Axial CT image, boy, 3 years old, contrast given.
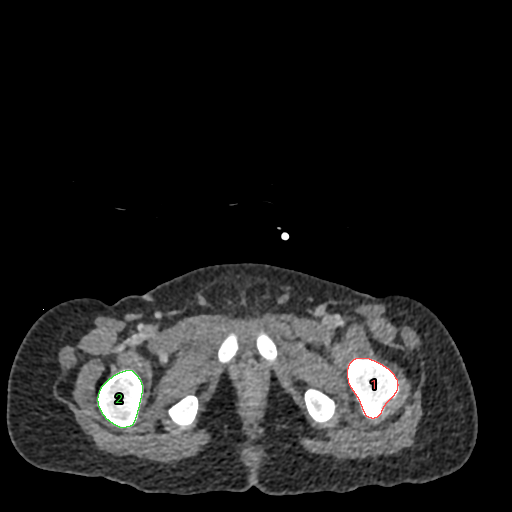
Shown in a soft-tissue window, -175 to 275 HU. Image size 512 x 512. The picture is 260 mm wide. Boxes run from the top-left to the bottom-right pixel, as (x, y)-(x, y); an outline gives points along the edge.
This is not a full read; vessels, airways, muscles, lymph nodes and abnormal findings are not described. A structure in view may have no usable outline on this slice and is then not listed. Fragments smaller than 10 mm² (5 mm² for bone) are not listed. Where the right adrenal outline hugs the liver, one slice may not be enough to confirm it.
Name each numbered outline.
1: left proximal femur
2: right proximal femur
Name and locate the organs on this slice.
[{"structure": "right proximal femur", "location": ["(97, 370)-(142, 427)"]},
{"structure": "left proximal femur", "location": ["(347, 358)-(398, 418)"]},
{"structure": "other bones", "location": ["(169, 395)-(198, 426)", "(218, 334)-(237, 361)", "(257, 334)-(277, 360)", "(304, 389)-(334, 422)"]},
{"structure": "skin surface", "location": ["outline (231, 263) (287, 268) (372, 295) (404, 296) (427, 307) (455, 343) (473, 389) (477, 432) (466, 461) (451, 473) (422, 483) (291, 495) (254, 490) (172, 494) (147, 492) (100, 477) (43, 469) (19, 453) (10, 438) (5, 418) (8, 379) (20, 344) (44, 313) (74, 299) (118, 300) (199, 268)"]}]